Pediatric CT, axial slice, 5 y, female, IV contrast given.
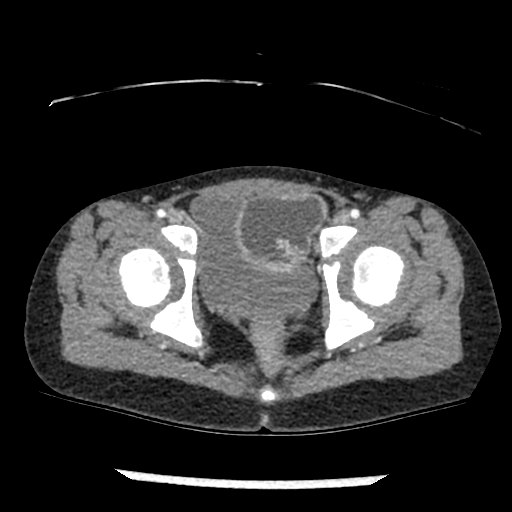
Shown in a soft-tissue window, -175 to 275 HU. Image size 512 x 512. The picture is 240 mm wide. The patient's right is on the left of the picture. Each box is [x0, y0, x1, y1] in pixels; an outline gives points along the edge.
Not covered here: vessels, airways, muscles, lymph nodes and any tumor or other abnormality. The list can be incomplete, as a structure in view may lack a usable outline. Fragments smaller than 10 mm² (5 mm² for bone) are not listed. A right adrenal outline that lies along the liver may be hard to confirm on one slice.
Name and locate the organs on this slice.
[{"structure": "head of the right femur", "location": ["[119, 249, 169, 306]"]},
{"structure": "bladder", "location": ["outline 223,191 236,191 244,198 236,231 241,249 252,262 275,271 297,265 313,270 318,290 308,308 279,318 257,318 219,311 205,303 198,275 204,235 190,211 190,203 197,196"]},
{"structure": "small bowel", "location": ["outline 264,192 316,194 327,204 325,219 311,235 308,256 283,269 273,269 251,259 239,238 238,224 246,201 255,194"]},
{"structure": "rectum", "location": ["[251, 328, 291, 375]"]},
{"structure": "uterus with cervix", "location": ["[251, 319, 284, 328]"]},
{"structure": "head of the left femur", "location": ["[353, 247, 404, 305]"]},
{"structure": "remaining bones", "location": ["outline 178,258 192,259 195,262 191,301 194,323 201,334 201,344 195,347 161,332 154,331 150,327 150,323 154,316 168,304 179,300 184,293 185,278 183,270 178,263", "[161, 225, 196, 254]", "[262, 390, 274, 399]", "[320, 225, 356, 257]", "outline 337,261 340,265 336,277 339,297 344,301 350,301 358,309 363,311 374,324 370,330 329,349 325,340 326,330 329,324 329,298 322,267 324,264 331,266"]},
{"structure": "body surface (skin)", "location": ["outline 256,165 306,169 409,194 442,208 463,226 486,266 499,314 499,328 491,353 476,383 464,397 438,409 342,431 306,435 235,435 175,427 89,405 60,394 41,379 26,349 26,304 40,258 65,222 87,205 112,194 208,170"]}]